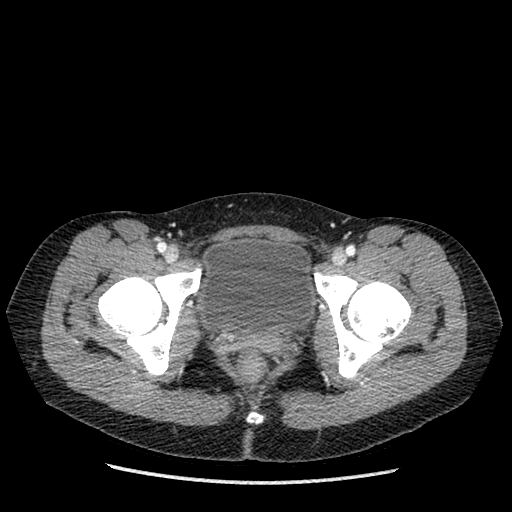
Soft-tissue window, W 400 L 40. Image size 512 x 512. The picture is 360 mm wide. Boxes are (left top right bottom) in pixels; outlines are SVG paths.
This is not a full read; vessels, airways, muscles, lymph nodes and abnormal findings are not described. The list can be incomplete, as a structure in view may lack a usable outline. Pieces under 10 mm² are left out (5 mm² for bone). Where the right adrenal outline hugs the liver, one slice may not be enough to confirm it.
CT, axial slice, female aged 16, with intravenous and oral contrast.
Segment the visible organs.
Urinary bladder: outline M241 238L293 244L307 253L314 304L305 326L295 331L250 333L215 331L203 325L198 303L205 277L204 254L215 244Z
Rectum: (236 350 265 383)
Uterus and cervix: (237 334 287 354)
Right femoral head: outline M131 277L139 278L151 284L160 298V312L155 324L146 332L133 336L118 333L107 323L99 309L101 296L118 282Z
Left femoral head: outline M372 283H384L394 288L403 297L410 309L409 318L403 329L384 342L370 341L361 337L352 328L348 317V308L355 293L362 287Z
Other bones: outline M196 268L201 271L198 288L182 302L178 322L169 344L168 367L162 374L156 375L146 367L139 355L128 345L127 338L144 334L157 323L165 324L167 321L169 309L155 287L153 282L156 277L182 271H193Z; (247 412 262 423); outline M316 272L322 275L347 276L358 283L357 290L340 308L339 317L347 330H352L365 340L382 345L379 351L362 363L354 374L348 377L341 375L338 370L339 352L337 350L339 346L332 317L328 312L329 307L317 291L314 279Z
Skin surface: outline M244 192L293 196L360 218L387 216L414 220L438 228L454 238L480 268L495 298L500 318L491 354L467 398L450 412L381 445L351 455L301 463L206 461L163 455L115 439L50 405L24 363L8 318L12 293L39 245L62 225L88 214L123 210L146 215L207 198Z